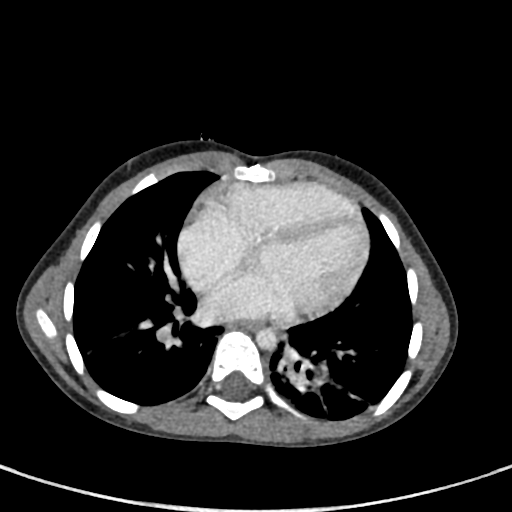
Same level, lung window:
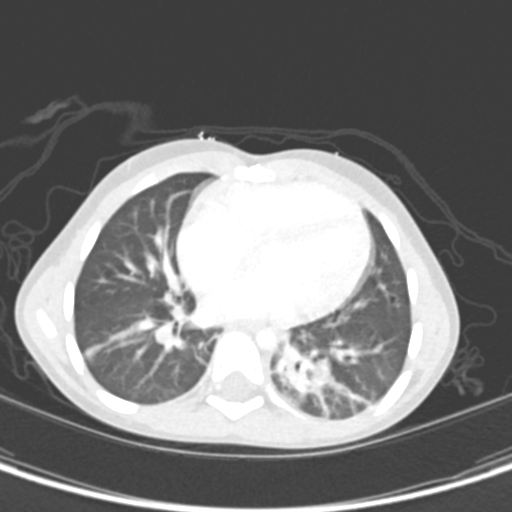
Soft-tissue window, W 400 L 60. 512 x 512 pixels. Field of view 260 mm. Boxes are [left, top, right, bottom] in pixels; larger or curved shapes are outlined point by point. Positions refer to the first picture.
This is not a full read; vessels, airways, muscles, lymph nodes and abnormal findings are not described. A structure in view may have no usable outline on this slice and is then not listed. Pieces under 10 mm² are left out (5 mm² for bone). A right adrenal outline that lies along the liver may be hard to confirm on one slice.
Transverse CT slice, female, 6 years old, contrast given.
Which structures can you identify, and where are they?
| Label | Position |
|---|---|
| Spinal canal | [221, 372, 250, 400] |
| Right lung | outline 180,172 208,172 214,178 195,189 177,232 177,271 172,267 166,247 168,227 163,232 159,229 153,237 161,253 159,267 168,286 163,301 170,309 171,319 156,324 147,315 112,335 109,340 121,340 135,332 150,330 163,346 163,351 168,352 173,347 181,350 186,345 180,336 185,326 202,330 218,328 220,331 211,337 215,344 203,374 188,391 159,403 137,403 105,389 88,370 74,334 74,289 84,261 110,217 129,198 with a hole 148,254 158,262 152,276 147,268; [175, 291, 195, 313] |
| Left lung | outline 366,211 379,221 397,253 405,273 411,312 411,332 403,367 385,394 376,401 365,399 336,381 330,372 328,359 314,359 318,355 317,349 312,349 307,355 290,342 292,328 327,316 340,308 360,287 367,268 373,263 372,235 364,216 with a hole 337,339 342,341 341,349 354,347 360,351 354,364 349,361 350,356 345,356 340,362 329,352 332,342; [297, 394, 322, 416]; outline 326,386 332,388 337,393 346,396 351,401 359,403 361,405 361,409 349,417 345,417 342,419 332,419 330,417 330,410 324,399 323,388 |
| Heart | outline 292,181 326,186 346,195 357,206 365,224 368,250 354,286 327,312 301,321 229,317 210,310 186,281 178,258 180,234 195,202 217,184 |
| Esophagus | [234, 320, 260, 332] |
| Right nipple region | [127, 156, 139, 170] |
| Bones | [37, 311, 55, 336]; [64, 284, 73, 318]; [66, 336, 83, 372]; [80, 224, 99, 257]; outline 101,391 132,403 135,405 136,409 131,413 123,413 112,409 100,399 98,393; [135, 175, 155, 191]; outline 210,396 214,396 228,402 238,403 245,403 256,397 260,397 262,403 258,407 250,410 243,415 235,419 232,419 208,402 208,398; [212, 332, 262, 383]; [235, 165, 271, 181]; [270, 390, 284, 405]; outline 405,372 408,372 410,376 407,384 400,395 385,411 382,413 377,413 376,411 381,402 400,376; [381, 215, 399, 245]; [408, 271, 417, 300]; [408, 324, 421, 356] |
| Skin surface | outline 192,139 212,140 252,154 308,150 338,156 372,174 400,202 439,265 457,313 457,337 446,367 428,393 404,416 364,437 319,447 165,439 130,431 92,415 71,400 39,365 22,338 16,314 20,291 34,266 111,172 146,150 |